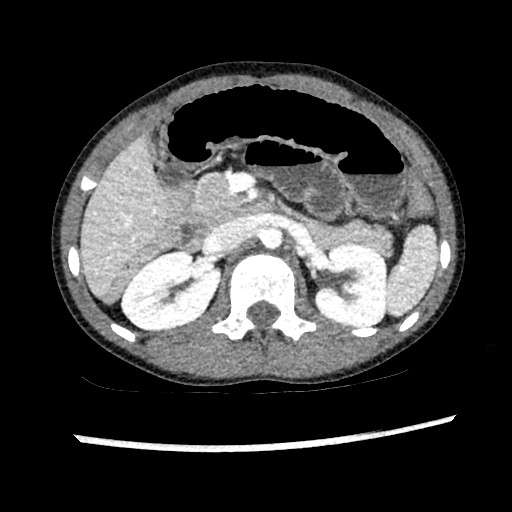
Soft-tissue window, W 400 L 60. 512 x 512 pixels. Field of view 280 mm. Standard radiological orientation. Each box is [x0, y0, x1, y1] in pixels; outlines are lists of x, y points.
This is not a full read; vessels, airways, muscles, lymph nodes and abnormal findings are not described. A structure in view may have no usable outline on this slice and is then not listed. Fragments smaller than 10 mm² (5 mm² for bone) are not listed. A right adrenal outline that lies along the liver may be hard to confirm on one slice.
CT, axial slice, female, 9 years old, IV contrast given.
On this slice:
[{"structure": "liver", "location": ["outline 141,135 145,136 151,170 165,201 165,223 155,239 125,260 113,276 107,292 96,297 80,261 84,214 113,159"]},
{"structure": "small intestine", "location": ["outline 195,178 190,191 191,208 182,212 177,219 175,233 176,248 153,257 139,268 129,279 115,302 103,302 101,299 110,290 116,274 126,261 139,249 155,241 164,231 168,220 168,207 163,190 180,188", "outline 248,83 276,84 309,92 351,106 371,118 399,149 408,165 405,195 394,214 386,219 342,214 329,221 322,220 285,199 271,183 249,170 236,148 219,150 193,170 169,156 165,127 178,106 220,88"]},
{"structure": "right kidney", "location": ["outline 176,251 191,254 191,272 185,280 173,286 171,294 179,293 208,270 218,268 220,274 212,297 205,310 186,323 168,329 143,329 124,314 121,308 122,295 132,278 144,266 155,258"]},
{"structure": "large intestine", "location": ["[147, 113, 169, 165]", "[405, 169, 436, 218]"]},
{"structure": "gallbladder", "location": ["[157, 162, 187, 188]"]},
{"structure": "duodenum", "location": ["[177, 211, 216, 251]", "[252, 199, 274, 212]"]},
{"structure": "pancreas", "location": ["[192, 172, 248, 220]", "outline 292,209 329,226 338,226 356,220 375,224 390,233 393,248 392,255 386,258 364,243 354,240 341,241 325,249 321,249 315,245 306,226 293,215"]},
{"structure": "spinal canal", "location": ["[246, 301, 281, 327]"]},
{"structure": "left kidney", "location": ["outline 347,242 371,249 385,263 385,310 381,319 371,325 354,327 339,323 325,316 315,303 316,294 324,287 335,290 344,300 352,297 344,289 344,284 356,278 355,271 340,264 328,254 335,246"]},
{"structure": "spleen", "location": ["outline 423,223 428,224 437,237 438,260 435,273 427,291 418,303 407,312 395,317 386,309 388,279 403,253 406,236 411,230"]},
{"structure": "bones", "location": ["[68, 247, 80, 275]", "[81, 176, 96, 190]", "[111, 324, 134, 341]", "outline 260,254 281,259 292,271 294,313 302,320 313,322 316,325 314,330 305,331 295,340 279,328 274,328 272,325 281,312 275,304 265,299 260,299 247,308 246,317 253,327 242,337 231,339 225,333 216,333 212,330 212,326 230,314 231,278 235,267 247,257", "[352, 327, 376, 336]", "[399, 312, 418, 331]", "[439, 241, 450, 267]"]},
{"structure": "skin surface", "location": ["outline 240,61 311,64 361,84 402,111 430,138 455,181 463,214 465,249 459,283 449,305 417,341 387,361 353,377 313,385 254,381 220,387 195,387 173,383 131,365 95,342 74,319 58,287 51,250 54,211 64,180 87,142 120,110 161,84 199,67"]}]